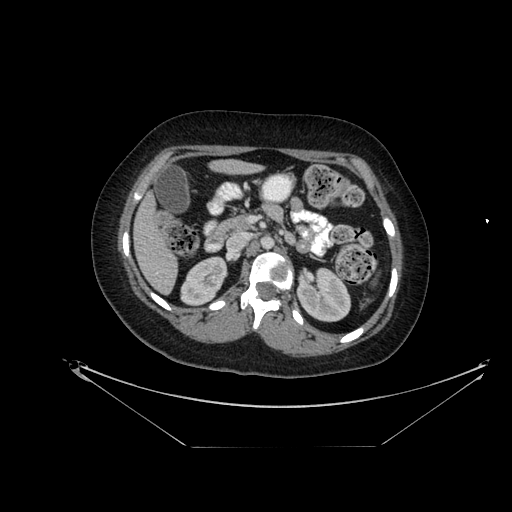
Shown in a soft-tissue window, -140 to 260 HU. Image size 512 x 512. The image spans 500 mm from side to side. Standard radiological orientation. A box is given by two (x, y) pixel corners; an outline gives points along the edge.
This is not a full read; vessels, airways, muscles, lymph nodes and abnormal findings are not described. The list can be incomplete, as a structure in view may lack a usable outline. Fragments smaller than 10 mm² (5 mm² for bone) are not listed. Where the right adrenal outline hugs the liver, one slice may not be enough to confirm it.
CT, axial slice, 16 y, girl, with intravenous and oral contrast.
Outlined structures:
| Structure | Location |
|---|---|
| Spinal canal | (256, 282)-(276, 299) |
| Liver | outline (150, 189) (155, 200) (155, 222) (167, 246) (177, 260) (175, 281) (167, 295) (155, 289) (144, 276) (136, 257) (133, 242) (133, 226) (136, 213) (144, 196); (208, 159)-(263, 174) |
| Gallbladder | (154, 165)-(189, 213) |
| Spleen | (371, 270)-(381, 285) |
| Stomach | (258, 172)-(295, 203) |
| Duodenum | outline (231, 218) (243, 218) (248, 224) (254, 228) (252, 230) (241, 230) (227, 235) (221, 247) (218, 250) (208, 252) (204, 246) (205, 241) (216, 230) (221, 222) |
| Small intestine | (203, 219)-(217, 236); outline (226, 181) (238, 184) (243, 191) (243, 197) (226, 201) (224, 204) (223, 211) (219, 215) (212, 215) (209, 213) (207, 209) (207, 203) (212, 198) (217, 188) (223, 182); outline (293, 196) (297, 196) (301, 200) (304, 209) (324, 216) (333, 224) (328, 233) (329, 240) (333, 245) (328, 247) (321, 257) (310, 251) (301, 253) (287, 242) (284, 237) (283, 227) (266, 214) (261, 206) (263, 203) (281, 206) (284, 211) (283, 224) (285, 228) (297, 237) (299, 234) (290, 215) (290, 200) |
| Large intestine | outline (160, 210) (169, 212) (198, 234) (200, 243) (197, 250) (192, 255) (185, 257) (180, 256) (175, 253) (170, 247) (156, 221) (156, 214); (303, 164)-(365, 209); (330, 225)-(378, 285) |
| Right kidney | (180, 256)-(227, 305) |
| Left kidney | (296, 267)-(350, 321) |
| Bones | (122, 233)-(128, 255); (134, 193)-(140, 199); outline (153, 293) (164, 300) (170, 308) (166, 309) (156, 302) (151, 296); (210, 300)-(224, 310); outline (268, 252) (279, 254) (284, 259) (283, 261) (279, 260) (277, 264) (269, 270) (269, 280) (258, 281) (256, 283) (255, 285) (258, 293) (256, 297) (262, 301) (269, 301) (274, 299) (279, 301) (279, 304) (276, 310) (267, 311) (262, 316) (258, 326) (255, 328) (253, 326) (255, 318) (254, 309) (249, 303) (242, 308) (241, 295) (248, 289) (250, 285) (249, 275) (252, 270) (254, 261) (258, 256); outline (288, 271) (292, 274) (292, 282) (289, 288) (287, 289) (278, 287) (274, 282) (284, 281) (287, 277); (292, 310)-(302, 324); outline (359, 328) (361, 328) (363, 331) (356, 338) (347, 342) (340, 341) (346, 334); (384, 218)-(394, 235); (389, 269)-(397, 295) |
| Skin surface | outline (198, 110) (331, 116) (360, 126) (387, 149) (419, 206) (429, 238) (429, 279) (423, 305) (409, 335) (390, 357) (370, 367) (318, 377) (278, 379) (240, 375) (173, 361) (143, 343) (120, 320) (103, 295) (92, 264) (90, 232) (98, 196) (116, 167) (153, 128) (174, 116) |